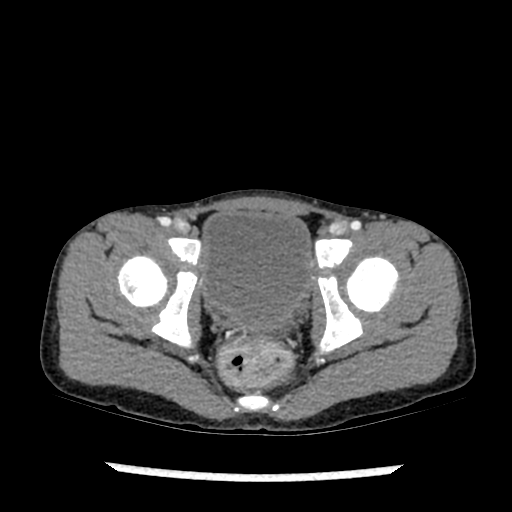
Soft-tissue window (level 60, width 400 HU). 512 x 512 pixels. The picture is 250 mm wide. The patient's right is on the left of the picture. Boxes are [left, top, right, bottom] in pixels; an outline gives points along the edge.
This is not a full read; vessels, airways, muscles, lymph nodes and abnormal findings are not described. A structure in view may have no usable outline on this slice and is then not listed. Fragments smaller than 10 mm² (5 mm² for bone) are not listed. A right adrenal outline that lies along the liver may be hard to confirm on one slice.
Transverse CT slice, boy, 6 years old, IV contrast given.
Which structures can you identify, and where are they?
| Structure | Location |
|---|---|
| Right femoral head | [119, 257, 167, 306] |
| Urinary bladder | outline 231,211 289,216 299,220 307,230 311,258 307,287 288,317 274,328 252,330 242,327 204,297 204,226 214,215 |
| Rectum | outline 248,333 262,333 271,336 291,352 292,364 289,373 278,383 260,389 243,390 228,385 221,377 217,366 220,348 229,339 |
| Left femoral head | [347, 258, 397, 311] |
| Other bones | outline 181,271 191,272 197,278 186,313 187,330 190,336 190,343 188,346 170,341 152,331 152,328 160,321 160,312 166,306 170,297 176,290 177,275; [168, 238, 200, 264]; [239, 395, 267, 409]; [273, 403, 281, 410]; [316, 239, 352, 267]; outline 332,276 337,282 337,290 340,298 359,320 362,333 338,347 323,351 320,343 326,328 326,313 318,278 329,278 |
| Skin surface | outline 259,189 293,192 394,214 420,224 442,239 461,263 469,290 475,364 468,380 453,391 396,411 306,433 217,432 154,421 82,401 64,393 49,380 40,357 46,299 56,260 75,233 95,219 123,208 173,204 224,192 |